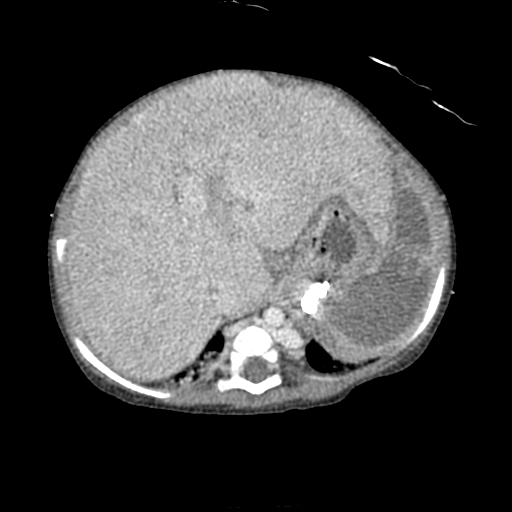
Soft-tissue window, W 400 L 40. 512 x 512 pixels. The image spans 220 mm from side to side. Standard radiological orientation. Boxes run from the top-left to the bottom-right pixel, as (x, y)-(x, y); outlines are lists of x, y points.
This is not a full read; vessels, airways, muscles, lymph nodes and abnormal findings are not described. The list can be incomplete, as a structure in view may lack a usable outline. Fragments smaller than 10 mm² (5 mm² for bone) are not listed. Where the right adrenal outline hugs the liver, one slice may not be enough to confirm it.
CT, axial slice, boy under 2 years old, contrast-enhanced.
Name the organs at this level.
Liver, right lung, spinal canal, stomach, spleen and left lung.
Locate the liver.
Outline (244, 73) (256, 74) (270, 86) (309, 88) (348, 111) (382, 140) (392, 165) (387, 239) (383, 245) (376, 240) (344, 195) (330, 195) (313, 210) (291, 247) (273, 249) (259, 245) (256, 248) (273, 277) (271, 291) (262, 303) (223, 314) (213, 325) (196, 357) (176, 373) (157, 381) (128, 377) (109, 365) (96, 351) (85, 335) (74, 308) (68, 244) (84, 173) (97, 150) (153, 103) (195, 82).
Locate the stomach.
Outline (335, 195) (344, 197) (350, 203) (370, 234) (363, 262) (346, 277) (316, 280) (302, 292) (275, 288) (274, 274) (264, 260) (261, 249) (275, 252) (291, 249) (316, 210).
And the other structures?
Right lung: (208, 335)-(223, 349)
Spinal canal: (244, 360)-(268, 382)
Spleen: outline (394, 156) (419, 188) (431, 213) (436, 241) (434, 277) (424, 313) (411, 336) (388, 350) (360, 353) (337, 344) (301, 310) (299, 304) (316, 282) (334, 284) (353, 275) (366, 259) (369, 238) (382, 247) (387, 244) (394, 189)
Left lung: outline (313, 341) (317, 343) (334, 360) (337, 361) (340, 364) (340, 366) (334, 370) (325, 372) (313, 368) (306, 358) (306, 347)
Bones: (56, 239)-(66, 259); outline (76, 339) (78, 339) (100, 362) (120, 377) (142, 388) (159, 391) (162, 393) (168, 393) (169, 395) (167, 397) (157, 397) (134, 390) (112, 379) (97, 368) (82, 354) (77, 346); outline (250, 326) (262, 328) (267, 332) (271, 339) (271, 343) (267, 350) (274, 350) (276, 352) (276, 358) (272, 362) (261, 355) (254, 354) (247, 356) (239, 367) (237, 374) (241, 378) (254, 384) (274, 375) (279, 377) (280, 382) (261, 393) (252, 393) (240, 387) (231, 387) (220, 390) (218, 383) (221, 380) (227, 381) (233, 376) (231, 369) (231, 353) (236, 350) (233, 346) (234, 341) (241, 330); outline (442, 268) (443, 283) (435, 310) (423, 329) (414, 337) (412, 337) (423, 321) (436, 281)
Skin surface: outline (234, 68) (282, 72) (332, 84) (366, 106) (420, 161) (441, 188) (453, 219) (456, 270) (451, 296) (431, 340) (412, 363) (358, 387) (333, 403) (251, 415) (186, 413) (135, 405) (96, 386) (81, 370) (62, 336) (52, 307) (48, 281) (47, 242) (52, 213) (83, 148) (116, 112) (172, 81) (211, 70)